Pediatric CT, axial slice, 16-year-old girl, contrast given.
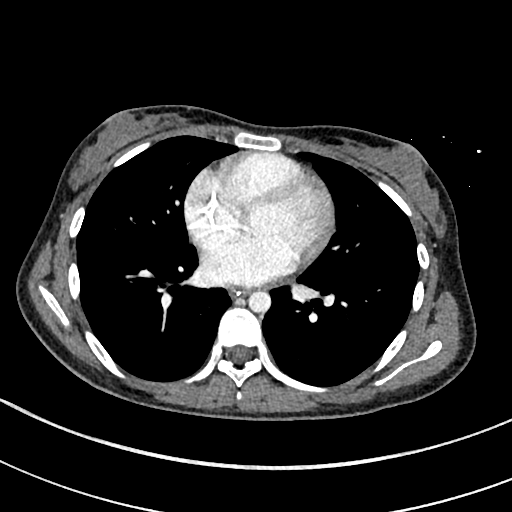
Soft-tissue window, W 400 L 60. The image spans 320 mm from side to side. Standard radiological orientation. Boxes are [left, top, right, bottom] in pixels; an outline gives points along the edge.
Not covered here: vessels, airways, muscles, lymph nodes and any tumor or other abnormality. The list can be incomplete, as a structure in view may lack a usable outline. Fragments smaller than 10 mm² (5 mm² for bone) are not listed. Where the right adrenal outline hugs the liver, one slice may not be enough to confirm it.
Structures:
| Structure | Location |
|---|---|
| Right breast | outline 144,110 190,114 195,117 195,120 188,124 156,131 129,143 106,158 71,192 67,184 68,172 74,158 87,141 115,114 123,111; area 13.7 cm² |
| Right lung | outline 178,136 204,138 228,144 235,150 211,160 187,186 182,202 183,221 187,244 195,249 197,264 191,274 180,281 165,280 156,284 162,311 159,331 163,333 166,327 166,316 174,299 168,289 175,284 206,290 222,288 230,303 219,318 213,342 203,362 184,377 157,381 135,375 117,363 94,332 80,298 76,242 88,204 104,179 115,168 159,142 with a hole 144,267 155,277 134,278 132,284 123,277; area 95.6 cm² |
| Heart | outline 245,150 282,154 310,169 322,181 331,199 333,230 319,253 285,283 205,287 194,279 200,255 185,222 186,194 206,166; area 64.5 cm² |
| Vertebral canal | outline 235,345 243,345 248,348 250,356 246,362 235,363 230,360 228,353 230,348 |
| Esophagus | [228, 287, 251, 298] |
| Left lung | outline 307,155 329,158 350,166 388,196 411,225 419,266 409,311 395,336 372,363 334,385 305,383 283,371 262,329 264,317 272,305 270,293 275,288 287,287 291,299 300,304 317,298 328,308 336,299 332,292 324,295 298,281 328,247 338,230 332,194 with a hole 312,308 318,315 313,324 307,319; area 79.3 cm² |
| Left breast | outline 322,134 347,135 390,144 403,143 413,147 435,176 443,194 448,216 445,237 443,239 436,237 422,212 393,178 345,151 313,139; area 17.0 cm² |
| Bone | outline 40,286 54,297 68,321 67,325 65,325 62,322 47,303 40,291; outline 72,264 75,264 79,277 79,291 75,298 70,293 68,283 68,272; outline 80,208 82,208 84,212 83,218 77,233 74,236 71,236 69,233 69,227 74,214; outline 87,332 93,335 103,347 117,370 122,374 122,377 110,371 92,351 86,339; outline 145,143 147,143 148,145 143,150 130,157 124,162 118,165 114,165 116,161 124,154 133,148; outline 234,308 245,309 256,318 260,328 261,342 266,349 267,356 281,373 302,384 323,389 323,391 302,390 288,385 273,376 263,363 240,386 236,385 231,377 218,368 219,361 229,361 233,368 242,370 246,362 260,358 257,345 247,346 240,343 231,346 222,345 218,358 214,359 215,363 211,371 205,377 187,381 198,374 209,362 213,348 218,342 222,317 227,311; outline 239,132 245,132 255,136 275,138 279,141 279,148 271,151 240,146 235,142 235,137; outline 403,331 405,332 405,339 401,347 384,366 378,370 375,370 387,348 394,339; outline 436,340 440,341 442,345 437,353 427,359 418,360 407,365 383,383 376,385 375,383 378,380 385,378 401,365 419,358 425,352 430,344; outline 381,182 390,187 406,203 411,212 410,215 408,215 380,187 379,184; [413, 282, 423, 310]; [417, 244, 429, 268] |
| Body surface (skin) | outline 158,104 196,106 267,126 347,126 412,146 441,181 457,222 458,253 475,319 475,345 461,371 426,397 353,419 250,423 197,419 132,405 95,389 61,363 36,336 20,310 16,296 20,267 46,215 62,171 78,145 112,115 130,108 |